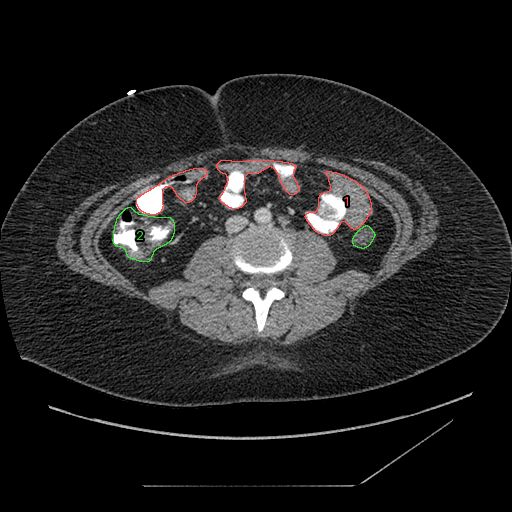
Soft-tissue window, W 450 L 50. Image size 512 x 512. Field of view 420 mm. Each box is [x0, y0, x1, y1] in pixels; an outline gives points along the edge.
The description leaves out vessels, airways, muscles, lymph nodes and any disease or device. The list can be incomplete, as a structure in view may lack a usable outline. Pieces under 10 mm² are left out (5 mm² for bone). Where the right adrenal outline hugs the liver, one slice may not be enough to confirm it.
CT, axial slice, boy aged 16, IV and oral contrast given.
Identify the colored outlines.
1: small bowel
2: large bowel
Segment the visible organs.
[{"structure": "large bowel", "location": ["outline 127,207 131,207 139,214 170,217 174,222 174,233 171,240 157,248 149,261 132,259 127,256 122,247 113,243 113,230 116,218", "outline 365,225 369,226 375,235 368,246 364,248 357,247 353,245 352,238 355,233"]},
{"structure": "small bowel", "location": ["outline 193,168 203,168 207,171 207,174 197,183 196,194 191,201 184,202 176,195 170,186 166,186 162,193 163,206 160,212 156,214 149,214 141,211 138,208 136,204 136,198 138,196 166,178", "outline 220,160 273,160 292,163 296,166 293,176 299,189 296,193 289,194 281,184 276,171 269,166 258,173 248,173 244,177 246,202 238,208 228,207 219,199 228,179 226,175 220,172 216,167 216,164", "outline 326,171 336,172 356,181 367,192 371,202 371,211 359,227 353,229 342,221 332,234 324,235 315,231 306,220 305,214 314,212 317,209 319,195 330,189"]},
{"structure": "bone", "location": ["outline 287,252 291,256 289,263 275,271 246,271 241,268 238,264 240,262 254,268 271,268 277,264", "outline 249,288 254,289 261,298 264,298 267,293 273,288 276,288 283,293 281,298 274,300 270,304 267,310 265,323 261,329 258,328 256,322 256,311 253,303 246,299 243,295 243,293"]},
{"structure": "body surface (skin)", "location": ["outline 254,74 300,74 362,90 416,120 465,162 491,195 510,231 510,292 496,325 466,352 421,375 359,395 304,403 251,402 191,409 159,407 106,395 28,362 18,349 1,290 1,225 18,192 44,155 84,118 132,92 177,84 212,91 230,80"]}]